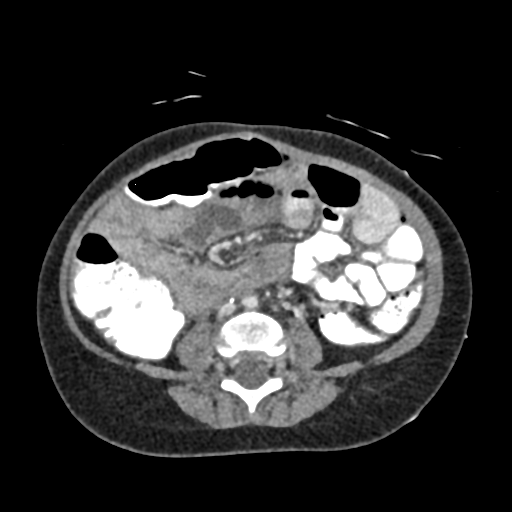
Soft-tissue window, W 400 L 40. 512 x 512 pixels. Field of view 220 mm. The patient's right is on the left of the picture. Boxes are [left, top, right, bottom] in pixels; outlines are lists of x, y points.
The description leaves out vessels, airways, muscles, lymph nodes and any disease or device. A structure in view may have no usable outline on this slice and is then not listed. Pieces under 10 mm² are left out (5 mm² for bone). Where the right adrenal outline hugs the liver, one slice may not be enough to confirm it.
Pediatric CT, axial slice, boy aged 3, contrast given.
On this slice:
- Large bowel: outline 87,231 103,234 125,262 162,279 173,294 175,309 186,315 186,322 164,359 143,359 121,352 72,301 68,290 70,261 78,239; outline 235,135 264,138 284,150 292,160 281,167 225,185 193,208 171,200 153,206 125,193 126,183 140,172 182,156 206,140; outline 422,267 425,269 423,302 408,325 392,339 376,345 341,346 330,343 320,332 317,323 320,312 330,309 354,313 371,310 395,291 408,286 414,279 416,271
- Small bowel: outline 299,159 359,176 384,192 398,206 422,245 422,259 408,284 394,290 376,305 363,306 324,299 305,285 283,282 229,297 190,317 177,308 174,292 163,278 125,260 103,232 86,229 100,206 118,192 152,208 172,202 194,210 226,186 283,168
- Bone: [218, 312, 285, 356]; outline 273,378 279,378 281,380 282,385 278,389 271,391 262,397 257,402 252,412 249,410 247,403 238,394 226,390 221,386 221,383 225,379 229,379 233,380 245,389 253,390 259,388 269,379
- Body surface (skin): outline 193,123 292,126 347,136 403,169 447,213 463,241 471,271 469,324 447,377 424,408 408,423 377,441 342,450 164,457 137,453 105,441 82,425 68,409 49,373 37,326 38,279 49,244 79,195 113,159 153,134